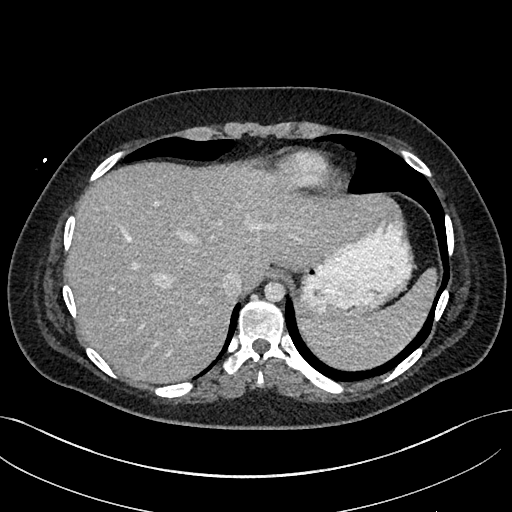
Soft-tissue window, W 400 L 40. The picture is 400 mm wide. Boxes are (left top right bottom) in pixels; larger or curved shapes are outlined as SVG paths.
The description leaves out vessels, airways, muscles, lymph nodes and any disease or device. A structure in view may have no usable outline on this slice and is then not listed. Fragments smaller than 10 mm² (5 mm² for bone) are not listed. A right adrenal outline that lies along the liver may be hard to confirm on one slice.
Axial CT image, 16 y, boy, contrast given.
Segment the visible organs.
- Liver: outline M235 162L260 168L272 185L288 194L303 189L348 195L383 194L396 203L402 218L387 216L370 223L300 271L270 264L265 277L233 304L225 337L216 356L191 378L160 383L121 374L91 344L76 307L72 246L82 200L106 174L124 166L174 163L190 168H208Z; 257.9 cm²
- Right lung: (126 138 233 161); (229 311 236 334); 10.8 cm²
- Spinal canal: (254 339 267 352)
- Esophagus: (268 267 290 279); 1.3 cm²
- Heart: outline M300 147L319 151L340 166L347 175V188L343 191L320 192L303 187L288 192L276 186L269 178L273 164L279 158Z; 16.3 cm²
- Left lung: outline M289 302L293 308V316L297 332L307 349L320 362L341 372H365L377 368L395 358L417 336L428 319H430L431 327L427 336L406 357L390 369L377 375H370L361 379H353L350 381H342L329 377L312 366L296 348L286 325V307Z; outline M333 134L357 136L377 143L398 156L429 183L443 211L447 245L445 264L440 253L434 223L421 203L401 191L365 193L351 191L350 183L356 171L358 156L342 143L327 138Z; (443 273 447 284); 35.5 cm²
- Spleen: outline M430 268L435 269L436 283L427 315L410 341L387 361L365 369H342L320 358L305 340L299 324L301 317L315 321H345L372 316L406 295Z; 38.1 cm²
- Stomach: outline M385 218L400 220L407 233L413 263L403 289L369 315L336 320L306 316L299 302V284L304 271L347 239Z; 49.5 cm²
- Bones: outline M64 286H67L71 290L76 310L75 316L71 314L64 300Z; (64 217 75 249); outline M88 348L92 349L99 355L107 364L115 376L114 377L102 370L90 359L86 352Z; outline M117 153H120V155L115 162L100 176L95 179H91L96 169L105 160Z; (156 382 191 397); outline M255 301L271 304L280 312L282 318L280 338L287 335L300 356L317 372L340 386L341 391L333 393L318 387L282 357L271 355L264 359V354L270 348V343L264 337H257L251 344L259 358L255 361L250 356L235 371L228 373L224 365L242 346L239 338L241 312L247 304Z with a hole M280 339L290 354L288 358L277 347Z; (229 339 237 351); (258 372 263 383); outline M418 349L421 350L419 357L407 369L395 377L385 381L399 364Z; outline M403 152H408L421 161L428 169L429 175L419 171L409 164Z; outline M444 291H446L448 295L447 302L441 315L438 319H436V307L440 296Z; (445 216 453 253)
- Skin surface: outline M254 86L331 88L378 98L414 116L451 149L475 185L493 221L505 262L503 315L485 356L468 371L441 381L388 411L362 421L315 429H216L165 423L123 411L45 377L26 358L12 329L8 311V272L20 233L58 167L89 132L129 106L184 90Z